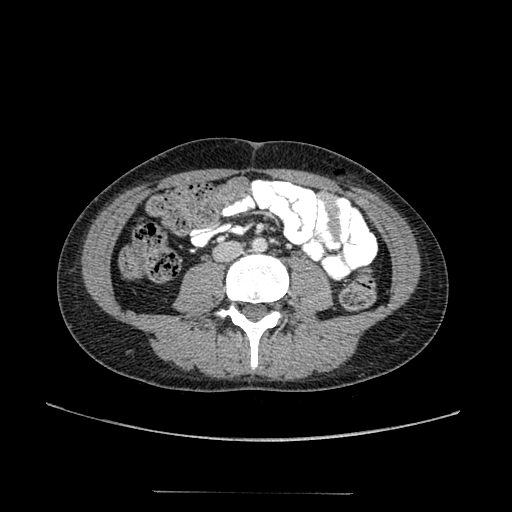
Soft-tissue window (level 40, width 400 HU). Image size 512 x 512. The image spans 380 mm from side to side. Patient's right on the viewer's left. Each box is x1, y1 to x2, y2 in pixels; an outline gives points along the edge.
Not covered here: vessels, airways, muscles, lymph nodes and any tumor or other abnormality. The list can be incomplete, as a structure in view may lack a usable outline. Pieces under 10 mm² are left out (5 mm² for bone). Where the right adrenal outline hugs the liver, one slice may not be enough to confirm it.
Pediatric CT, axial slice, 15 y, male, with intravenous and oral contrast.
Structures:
| Organ or tissue | Where |
|---|---|
| Small bowel | outline [255, 179, 282, 180, 315, 191, 332, 191, 348, 199, 361, 212, 377, 241, 373, 260, 359, 265, 344, 279, 335, 281, 317, 261, 289, 240, 275, 214, 261, 208, 226, 220, 231, 223, 248, 222, 250, 226, 245, 232, 215, 235, 201, 247, 192, 244, 189, 233, 213, 227, 226, 208, 252, 194] |
| Large bowel | outline [237, 175, 246, 177, 250, 182, 251, 189, 246, 196, 222, 208, 217, 219, 209, 225, 193, 228, 182, 237, 168, 233, 169, 245, 182, 258, 182, 267, 173, 279, 162, 284, 150, 284, 141, 277, 130, 282, 125, 279, 117, 263, 118, 249, 130, 237, 132, 221, 143, 213, 144, 203, 150, 196, 169, 191, 178, 183, 209, 182, 217, 185]; x1=338 y1=265 x2=377 y2=311 |
| Bone | outline [231, 306, 233, 306, 249, 321, 252, 322, 257, 322, 263, 317, 275, 311, 278, 312, 280, 315, 276, 324, 273, 327, 266, 328, 259, 338, 257, 353, 258, 362, 255, 367, 252, 367, 250, 363, 250, 344, 245, 331, 240, 326, 236, 325, 229, 315, 222, 316, 218, 313, 222, 310, 228, 310]; outline [255, 254, 271, 256, 284, 266, 288, 276, 287, 291, 279, 299, 271, 302, 261, 301, 254, 303, 230, 299, 225, 290, 226, 276, 230, 267, 241, 258] |
| Body surface (skin) | outline [206, 138, 236, 138, 253, 142, 283, 140, 319, 146, 363, 166, 403, 198, 435, 237, 447, 272, 445, 311, 429, 342, 407, 362, 387, 373, 352, 385, 319, 391, 178, 391, 134, 381, 92, 358, 68, 329, 58, 301, 58, 264, 68, 233, 93, 199, 119, 177, 170, 148] |